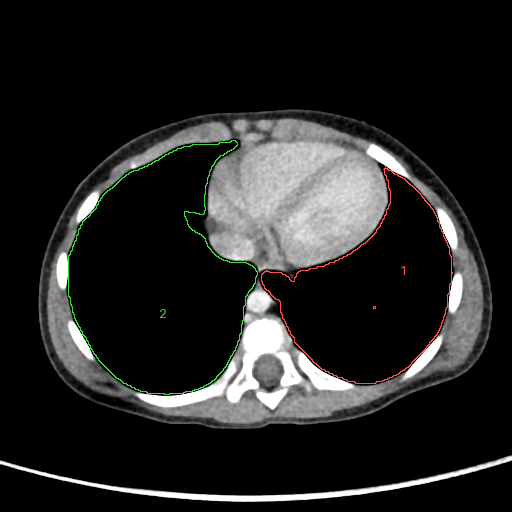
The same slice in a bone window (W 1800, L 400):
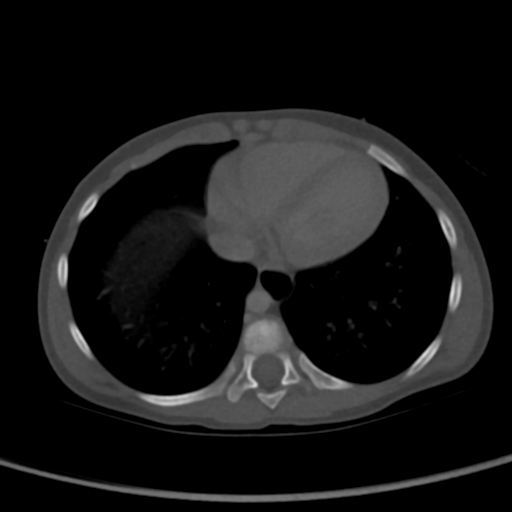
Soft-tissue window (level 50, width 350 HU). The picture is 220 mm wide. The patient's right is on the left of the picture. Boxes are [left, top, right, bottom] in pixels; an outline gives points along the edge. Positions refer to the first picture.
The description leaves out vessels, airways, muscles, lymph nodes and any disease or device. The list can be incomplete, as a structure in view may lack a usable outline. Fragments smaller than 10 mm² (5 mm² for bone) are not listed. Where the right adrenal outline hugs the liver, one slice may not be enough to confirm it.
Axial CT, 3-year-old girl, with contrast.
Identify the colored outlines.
1: left lung
2: right lung
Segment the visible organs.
Vertebral canal: [253, 356, 281, 383]. The right lung is at outline 231,140 235,140 237,145 221,155 209,172 204,213 185,211 184,215 188,225 205,238 217,256 230,262 246,262 257,271 255,283 245,297 239,340 223,370 203,387 169,394 140,391 116,378 98,360 82,334 68,296 68,255 82,221 96,207 102,195 126,174 183,146. The left lung is at outline 385,167 404,178 433,209 449,247 451,283 441,326 411,364 382,381 355,383 321,369 294,342 282,318 280,302 264,288 261,274 266,270 281,272 293,281 298,271 333,262 364,243 380,225 390,202. Heart: outline 278,141 312,141 339,146 364,155 378,167 385,184 385,201 376,224 362,239 321,261 283,267 249,257 224,237 213,218 209,201 209,184 215,166 244,148. Esophagus at [258, 267, 293, 302]. Bone at [56, 253, 67, 287]; [68, 322, 92, 358]; [77, 192, 98, 221]; outline 232,362 234,363 235,371 227,379 226,384 220,394 178,406 156,405 142,399 139,396 139,394 156,396 176,396 208,388 218,384 224,379 224,376; outline 263,319 274,320 281,327 283,341 277,351 285,352 289,355 295,370 301,378 299,382 285,387 285,394 273,408 257,396 258,392 270,394 285,387 281,384 284,365 281,359 273,352 261,353 253,362 252,376 258,383 256,388 246,389 235,402 230,401 227,396 228,388 237,378 244,364 243,358 246,350 243,339 245,331 251,323; outline 301,353 322,372 346,382 352,386 347,389 339,390 320,389 316,387 310,377 301,368 299,364 299,355; [367, 145, 406, 175]; outline 439,337 441,338 441,342 432,358 414,374 406,377 406,373 413,364 427,348; [438, 210, 457, 248]; [449, 274, 462, 311]. Body surface (skin): outline 286,108 331,112 379,128 409,148 451,192 475,233 491,285 491,326 475,363 448,381 406,395 368,415 319,425 281,425 259,429 174,425 113,409 77,393 53,367 43,343 39,319 39,288 46,250 77,188 121,146 161,126 204,114.